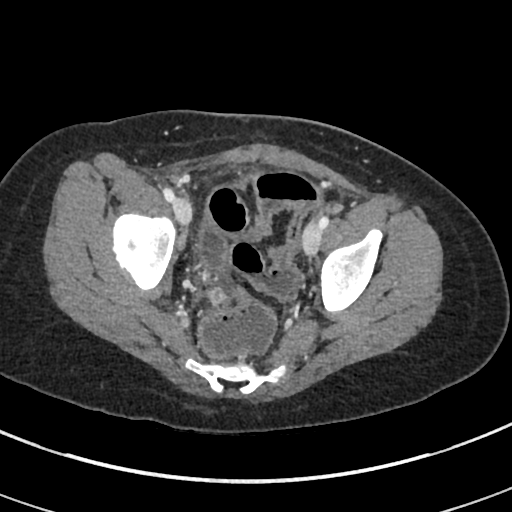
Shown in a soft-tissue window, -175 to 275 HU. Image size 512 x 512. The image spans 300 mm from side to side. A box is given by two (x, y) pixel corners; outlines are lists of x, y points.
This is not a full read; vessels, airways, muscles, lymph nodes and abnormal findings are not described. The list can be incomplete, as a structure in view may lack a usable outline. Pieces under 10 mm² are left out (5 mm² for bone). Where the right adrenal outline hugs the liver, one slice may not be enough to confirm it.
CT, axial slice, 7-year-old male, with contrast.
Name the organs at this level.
Large bowel and bladder.
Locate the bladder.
Outline (204, 211) (206, 212) (210, 225) (223, 237) (227, 245) (225, 270) (222, 273) (217, 274) (209, 270) (200, 254) (198, 241) (199, 223) (202, 213).
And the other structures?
Large bowel: outline (278, 169) (295, 170) (306, 175) (324, 197) (323, 202) (304, 219) (301, 250) (293, 258) (304, 279) (294, 297) (282, 301) (258, 291) (241, 274) (233, 272) (232, 278) (269, 307) (277, 322) (264, 354) (214, 360) (200, 345) (198, 323) (205, 313) (229, 308) (234, 300) (225, 280) (230, 242) (212, 223) (206, 198) (214, 187) (228, 183) (244, 200) (249, 219) (253, 221) (257, 213) (252, 190) (254, 176) (258, 171)
Bone: outline (124, 214) (137, 214) (150, 218) (165, 217) (173, 225) (174, 242) (168, 264) (160, 280) (152, 288) (142, 289) (116, 259) (113, 250) (113, 228) (116, 220); outline (189, 359) (192, 359) (202, 365) (218, 365) (225, 368) (247, 366) (257, 376) (267, 376) (273, 370) (282, 365) (285, 369) (275, 382) (265, 380) (249, 393) (243, 393) (240, 389) (250, 382) (248, 379) (231, 380) (223, 377) (217, 377) (216, 380) (222, 386) (222, 388) (220, 391) (216, 391) (211, 387) (210, 383) (203, 376) (186, 366) (186, 362); outline (372, 229) (379, 230) (382, 235) (368, 282) (348, 306) (341, 310) (329, 311) (324, 305) (321, 293) (321, 270) (324, 261) (334, 250) (361, 241)
Body surface (skin): outline (170, 109) (277, 114) (325, 122) (384, 146) (442, 183) (483, 225) (510, 283) (510, 329) (493, 356) (468, 378) (407, 407) (354, 421) (250, 435) (179, 431) (149, 421) (87, 411) (1, 379) (1, 175) (33, 144) (60, 128)